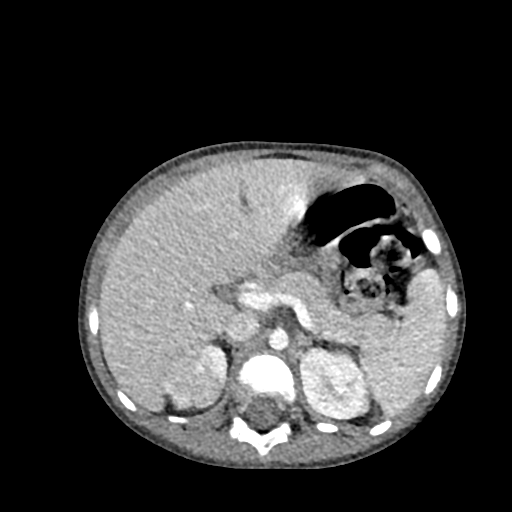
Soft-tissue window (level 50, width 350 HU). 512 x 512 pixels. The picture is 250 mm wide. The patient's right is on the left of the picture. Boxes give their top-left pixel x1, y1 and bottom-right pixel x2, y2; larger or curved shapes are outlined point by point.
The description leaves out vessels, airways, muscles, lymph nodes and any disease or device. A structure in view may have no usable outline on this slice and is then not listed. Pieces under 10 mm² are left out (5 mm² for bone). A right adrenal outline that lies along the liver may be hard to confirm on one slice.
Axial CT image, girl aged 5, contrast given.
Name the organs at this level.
Liver, right kidney, gallbladder, spinal canal, duodenum, pancreas, stomach, left adrenal gland, left kidney, small intestine, large intestine and spleen.
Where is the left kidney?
Outline [313, 347, 327, 351, 340, 350, 353, 360, 368, 389, 369, 406, 365, 412, 352, 418, 338, 419, 319, 413, 309, 404, 302, 386, 300, 362, 303, 354]; about 9.3 cm² on this slice.
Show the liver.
Outline [266, 159, 324, 164, 365, 178, 325, 190, 306, 201, 294, 213, 271, 255, 250, 275, 209, 287, 215, 298, 235, 307, 237, 312, 215, 336, 183, 347, 168, 360, 162, 377, 166, 404, 159, 410, 146, 409, 118, 385, 102, 347, 100, 302, 112, 255, 130, 224, 166, 192, 223, 166]; about 70.2 cm² on this slice.
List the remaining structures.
- Right kidney: outline [197, 344, 212, 344, 223, 351, 227, 368, 225, 381, 219, 395, 211, 404, 178, 410, 164, 386, 166, 369, 178, 353]; about 7.9 cm² on this slice
- Gallbladder: x1=217 y1=288 x2=233 y2=303
- Spinal canal: x1=246 y1=399 x2=279 y2=427
- Duodenum: x1=256 y1=261 x2=278 y2=276
- Pancreas: outline [290, 272, 300, 272, 315, 278, 331, 307, 342, 315, 354, 318, 379, 316, 391, 320, 395, 325, 394, 335, 386, 342, 369, 345, 331, 341, 319, 337, 312, 329, 303, 304, 291, 295, 275, 292, 270, 288, 273, 281]; about 8.9 cm² on this slice
- Stomach: outline [361, 182, 375, 182, 392, 194, 397, 207, 392, 219, 371, 221, 350, 229, 317, 257, 300, 267, 287, 268, 275, 261, 276, 250, 295, 228, 313, 199, 328, 191]; about 12.6 cm² on this slice
- Left adrenal gland: x1=296 y1=333 x2=313 y2=345
- Small intestine: x1=318 y1=252 x2=339 y2=302; about 1.7 cm² on this slice
- Large intestine: outline [383, 222, 399, 222, 410, 228, 421, 239, 422, 253, 397, 282, 378, 313, 350, 315, 339, 304, 338, 277, 344, 258, 337, 244, 356, 228]; about 14.1 cm² on this slice
- Spleen: outline [425, 269, 435, 270, 441, 281, 445, 306, 443, 340, 421, 393, 397, 413, 385, 416, 361, 369, 359, 351, 389, 343, 397, 336, 408, 305, 408, 284]; about 16.5 cm² on this slice
- Skeleton: x1=89 y1=310 x2=98 y2=333; x1=118 y1=392 x2=135 y2=409; x1=169 y1=416 x2=185 y2=422; outline [236, 417, 241, 419, 248, 428, 260, 436, 269, 433, 283, 424, 287, 424, 289, 428, 289, 432, 286, 434, 287, 439, 283, 442, 274, 444, 266, 453, 261, 454, 257, 448, 249, 442, 240, 441, 236, 437, 233, 437, 231, 435, 230, 431, 234, 424, 234, 418]; x1=240 y1=355 x2=294 y2=400; x1=317 y1=423 x2=337 y2=432; x1=370 y1=421 x2=390 y2=435; x1=422 y1=230 x2=440 y2=253; x1=425 y1=366 x2=441 y2=393; x1=446 y1=289 x2=457 y2=316
- Outer skin contour: outline [234, 141, 325, 143, 362, 148, 388, 156, 419, 181, 445, 227, 457, 256, 465, 293, 465, 329, 457, 364, 445, 391, 428, 415, 402, 438, 380, 451, 341, 465, 315, 469, 241, 469, 200, 463, 172, 453, 129, 428, 110, 409, 90, 377, 78, 334, 78, 297, 86, 256, 102, 222, 121, 196, 156, 166, 196, 148]